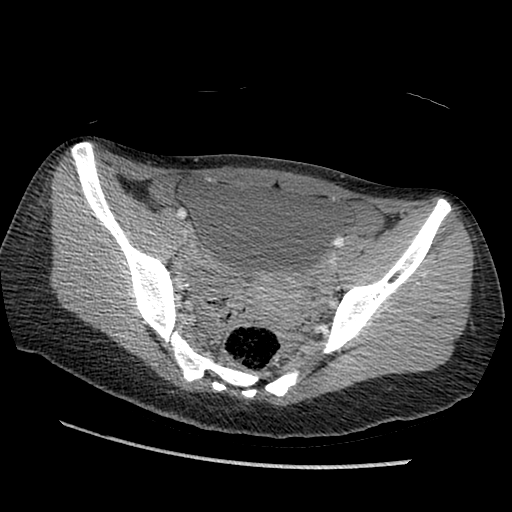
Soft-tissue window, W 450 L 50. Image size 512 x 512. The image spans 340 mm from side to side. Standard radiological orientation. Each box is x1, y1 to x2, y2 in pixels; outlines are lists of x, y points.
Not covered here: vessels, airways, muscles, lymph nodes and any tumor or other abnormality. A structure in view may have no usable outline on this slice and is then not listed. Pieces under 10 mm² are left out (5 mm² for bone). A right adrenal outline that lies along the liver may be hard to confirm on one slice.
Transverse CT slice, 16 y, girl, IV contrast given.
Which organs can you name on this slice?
Small bowel, bladder, rectum and uterus with cervix.
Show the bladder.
Outline [187, 177, 341, 200, 352, 210, 353, 220, 345, 232, 334, 237, 327, 248, 300, 271, 235, 267, 223, 262, 200, 239, 187, 206, 177, 195, 180, 182].
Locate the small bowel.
Outline [222, 282, 234, 283, 243, 287, 249, 303, 250, 319, 231, 324, 217, 341, 211, 342, 198, 323, 194, 310, 194, 300, 200, 288, 208, 284].
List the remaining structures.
- Rectum: outline [245, 323, 265, 324, 275, 330, 281, 338, 282, 347, 279, 357, 271, 366, 263, 370, 255, 372, 242, 370, 231, 363, 222, 352, 224, 339, 230, 329]
- Uterus with cervix: outline [262, 273, 291, 274, 301, 280, 305, 291, 303, 307, 299, 315, 290, 323, 286, 325, 266, 323, 254, 313, 250, 303, 250, 285, 253, 278]
- Bone: outline [83, 142, 91, 145, 104, 199, 129, 243, 142, 253, 157, 258, 169, 273, 175, 305, 171, 331, 176, 331, 197, 354, 215, 364, 256, 376, 257, 380, 252, 384, 236, 385, 208, 368, 203, 370, 201, 377, 188, 381, 176, 359, 172, 343, 145, 322, 136, 303, 126, 257, 116, 239, 94, 214, 83, 192, 72, 155, 72, 148]; x1=212 y1=382 x2=225 y2=390; x1=242 y1=389 x2=256 y2=397; outline [295, 371, 297, 373, 295, 383, 291, 385, 283, 395, 278, 396, 269, 392, 265, 388, 268, 384, 275, 381, 278, 378, 287, 373]; outline [439, 199, 445, 200, 450, 210, 438, 226, 420, 264, 380, 304, 353, 337, 339, 348, 325, 352, 335, 312, 344, 295, 354, 286, 378, 281, 389, 271, 408, 248]
- Body surface (skin): outline [81, 136, 95, 136, 136, 150, 168, 156, 245, 154, 292, 160, 387, 186, 431, 188, 455, 196, 469, 210, 483, 235, 503, 302, 499, 332, 476, 384, 451, 407, 420, 419, 385, 423, 340, 437, 269, 439, 234, 432, 205, 431, 160, 417, 104, 393, 46, 359, 25, 351, 14, 338, 1, 296, 1, 238, 40, 165, 58, 146]